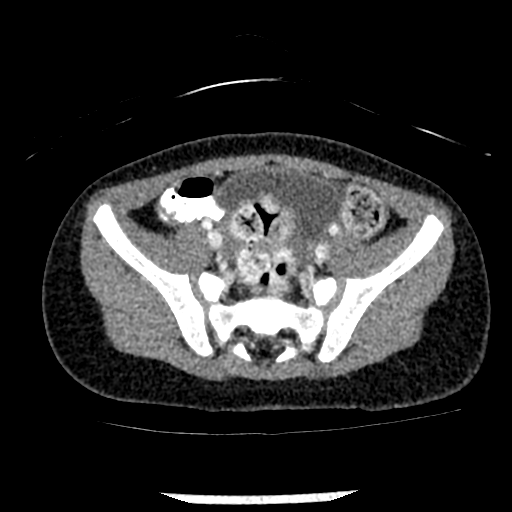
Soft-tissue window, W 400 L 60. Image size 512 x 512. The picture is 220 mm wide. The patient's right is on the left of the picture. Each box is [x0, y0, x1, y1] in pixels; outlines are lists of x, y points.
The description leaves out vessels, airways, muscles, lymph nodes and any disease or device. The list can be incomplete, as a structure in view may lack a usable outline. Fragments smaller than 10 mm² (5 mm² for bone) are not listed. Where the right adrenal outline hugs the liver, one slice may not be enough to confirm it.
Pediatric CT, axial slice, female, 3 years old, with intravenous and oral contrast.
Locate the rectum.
Outline 282,246 289,247 297,260 297,273 292,287 282,295 253,293 244,285 236,272 235,257 238,250 242,248 249,250 274,250.
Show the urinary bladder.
Outline 262,166 281,167 309,174 325,180 336,189 339,215 326,227 317,241 311,244 298,243 294,236 292,213 271,199 249,200 232,211 222,205 220,189 228,177.
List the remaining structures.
Large intestine: outline 193,174 209,174 215,178 217,202 226,213 217,222 203,218 177,227 170,227 159,216 155,205 156,200 169,184 179,178; outline 262,201 273,202 288,211 292,220 291,234 284,244 276,248 253,249 244,247 235,239 230,230 230,218 235,211 245,204; [341, 180, 386, 239]
Bones: outline 103,204 110,207 125,236 146,258 163,270 186,277 191,293 204,312 205,332 211,347 208,355 201,355 190,346 160,292 107,242 94,221 94,215; [200, 275, 221, 300]; outline 250,300 281,300 304,309 315,307 322,314 323,324 307,348 303,347 298,332 292,327 282,327 273,334 267,334 257,333 248,325 239,324 233,328 225,341 221,341 208,316 212,304 233,306 238,303 244,304; [233, 344, 249, 360]; [277, 347, 295, 361]; [314, 279, 335, 305]; outline 431,214 443,226 435,243 419,261 389,283 370,302 339,353 329,361 322,361 318,355 326,336 328,317 344,298 348,282 371,278 386,269 412,242 426,217
Skin surface: outline 262,131 312,134 356,146 427,178 456,202 479,243 490,295 487,350 479,370 466,386 439,401 390,411 218,412 111,399 86,388 63,368 46,335 42,284 54,236 78,196 108,172 159,150 217,134